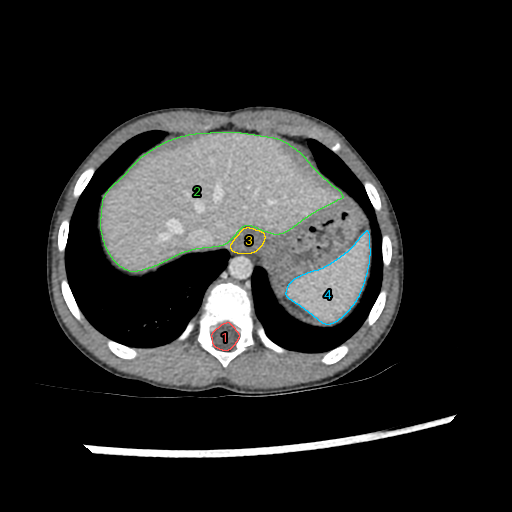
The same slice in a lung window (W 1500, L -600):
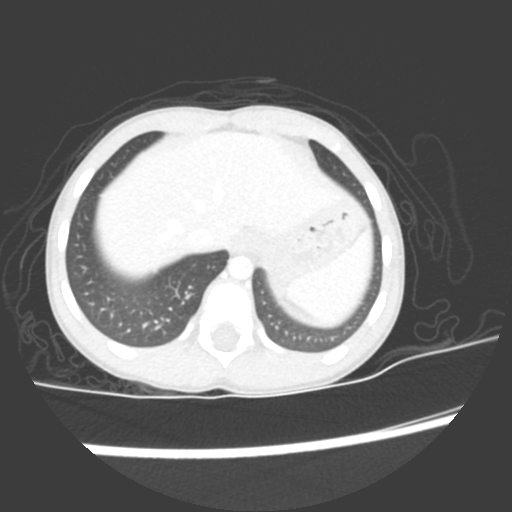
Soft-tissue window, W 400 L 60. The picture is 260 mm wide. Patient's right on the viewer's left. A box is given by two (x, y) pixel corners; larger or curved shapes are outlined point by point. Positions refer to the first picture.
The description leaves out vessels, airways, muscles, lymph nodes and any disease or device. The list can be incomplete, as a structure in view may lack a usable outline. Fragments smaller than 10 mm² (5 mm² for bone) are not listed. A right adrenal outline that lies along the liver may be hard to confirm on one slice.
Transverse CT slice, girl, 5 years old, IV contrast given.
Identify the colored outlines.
1: vertebral canal
2: liver
3: esophagus
4: spleen
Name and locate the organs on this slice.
- Vertebral canal: (211, 322)-(239, 350)
- Right lung: outline (152, 131) (164, 135) (138, 153) (99, 194) (95, 236) (106, 264) (114, 272) (138, 280) (189, 254) (225, 250) (228, 257) (225, 266) (205, 288) (197, 310) (175, 338) (152, 347) (136, 347) (112, 339) (88, 320) (68, 282) (66, 245) (76, 205) (96, 171) (123, 144) (139, 134)
- Left lung: outline (313, 140) (335, 154) (361, 183) (381, 236) (382, 266) (379, 292) (359, 327) (331, 349) (308, 352) (283, 347) (266, 334) (254, 307) (254, 270) (264, 270) (277, 303) (291, 317) (309, 326) (332, 328) (348, 318) (361, 302) (373, 261) (370, 219) (351, 195) (322, 172) (309, 145)
- Esophagus: (230, 227)-(265, 253)
- Liver: outline (210, 132) (240, 132) (280, 139) (299, 151) (343, 197) (283, 233) (273, 234) (245, 225) (223, 245) (185, 251) (142, 270) (129, 271) (119, 266) (108, 253) (100, 230) (105, 193) (141, 156) (156, 146) (180, 136)
- Spleen: outline (366, 230) (369, 233) (370, 248) (367, 273) (359, 296) (341, 318) (330, 324) (322, 323) (286, 296) (287, 286) (294, 278) (322, 268) (338, 258)
- Stomach: outline (343, 199) (351, 199) (356, 203) (365, 216) (367, 227) (334, 259) (320, 267) (294, 275) (285, 285) (281, 285) (273, 274) (266, 253) (269, 240) (274, 235) (289, 232) (310, 216)
- Bone: (58, 221)-(68, 250); (62, 281)-(79, 318); (74, 169)-(93, 195); (108, 342)-(136, 359); (181, 325)-(191, 338); outline (221, 284) (232, 284) (239, 287) (246, 294) (249, 300) (249, 317) (251, 319) (251, 338) (253, 342) (231, 359) (226, 366) (198, 341) (200, 321) (206, 313) (206, 304) (213, 289) with a hole (224, 319) (230, 320) (240, 329) (240, 338) (236, 344) (237, 349) (232, 352) (222, 352) (212, 347) (209, 333) (210, 326); outline (259, 330) (262, 330) (265, 336) (282, 350) (278, 352) (268, 347) (260, 337); (322, 346)-(347, 364); (332, 144)-(339, 150); (365, 183)-(380, 209); (368, 292)-(385, 324); (382, 236)-(391, 264)
- Body surface (skin): outline (257, 106) (293, 110) (324, 122) (348, 142) (383, 189) (397, 223) (402, 252) (401, 297) (389, 331) (377, 348) (343, 377) (323, 387) (294, 393) (246, 396) (217, 390) (172, 391) (111, 373) (87, 357) (69, 339) (50, 300) (49, 233) (66, 186) (93, 150) (114, 130) (134, 118) (168, 108) (234, 110)